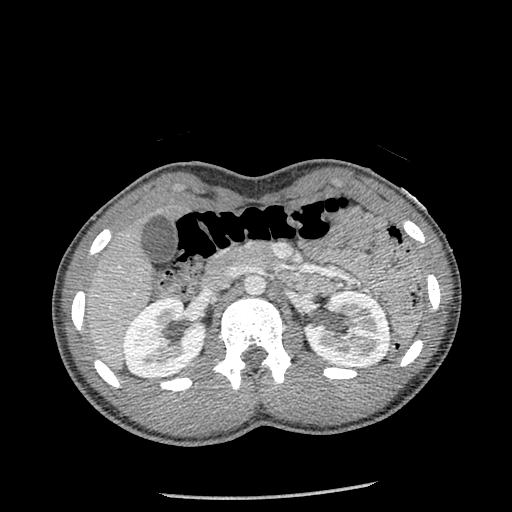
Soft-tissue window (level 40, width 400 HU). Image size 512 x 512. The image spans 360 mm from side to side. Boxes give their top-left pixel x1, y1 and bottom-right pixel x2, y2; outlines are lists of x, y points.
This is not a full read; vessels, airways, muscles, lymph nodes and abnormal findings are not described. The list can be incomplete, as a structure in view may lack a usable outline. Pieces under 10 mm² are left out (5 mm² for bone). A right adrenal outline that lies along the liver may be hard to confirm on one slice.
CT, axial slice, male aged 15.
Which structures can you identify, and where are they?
The spinal canal is at outline [250, 347, 261, 347, 265, 351, 265, 357, 260, 363, 249, 364, 242, 359, 241, 355, 243, 351]. Liver at outline [137, 219, 142, 220, 137, 229, 137, 246, 151, 266, 151, 286, 147, 300, 123, 331, 120, 341, 122, 367, 118, 370, 106, 363, 94, 347, 87, 324, 87, 301, 92, 277, 108, 246, 119, 231]; outline [173, 205, 184, 205, 187, 206, 189, 209, 175, 218, 172, 218, 166, 213, 157, 211, 162, 207]. Gallbladder: outline [156, 213, 166, 215, 173, 223, 176, 231, 177, 242, 175, 251, 172, 257, 164, 262, 153, 262, 145, 257, 142, 253, 139, 242, 142, 224, 149, 216]. The pancreas is at outline [252, 243, 262, 243, 270, 246, 273, 255, 277, 259, 277, 263, 271, 268, 240, 264, 237, 261, 238, 251, 242, 247]. Duodenum: outline [224, 250, 233, 250, 235, 252, 235, 257, 232, 262, 220, 271, 207, 271, 204, 267, 206, 261]. Small intestine: outline [296, 274, 311, 274, 330, 278, 338, 284, 339, 289, 327, 296, 319, 296, 310, 293, 296, 291, 290, 288, 283, 278, 284, 275]; outline [355, 203, 392, 222, 415, 253, 421, 277, 422, 315, 410, 338, 393, 329, 384, 306, 362, 283, 337, 266, 311, 259, 299, 245, 326, 240, 338, 218]. The large intestine is at outline [331, 193, 341, 194, 347, 203, 325, 237, 314, 241, 245, 241, 225, 247, 203, 261, 199, 285, 187, 301, 175, 295, 152, 298, 153, 267, 165, 266, 176, 256, 179, 249, 176, 220, 184, 214, 197, 209, 301, 203]; outline [394, 335, 407, 340, 407, 343, 399, 352, 391, 357, 388, 357, 391, 347, 392, 336]. The right kidney is at outline [163, 298, 176, 298, 183, 304, 182, 313, 171, 329, 178, 333, 186, 326, 201, 324, 204, 330, 203, 343, 197, 355, 173, 374, 159, 378, 139, 377, 132, 374, 126, 366, 123, 339, 135, 317, 151, 303]. Left kidney at outline [343, 291, 356, 291, 371, 297, 379, 304, 387, 318, 389, 347, 386, 354, 372, 365, 351, 367, 331, 363, 314, 352, 306, 337, 305, 328, 310, 324, 316, 324, 331, 332, 342, 332, 346, 328, 346, 319, 332, 311, 328, 305, 330, 297]. Bones: outline [79, 292, 81, 292, 84, 297, 84, 311, 81, 326, 78, 328, 72, 319, 72, 303, 75, 296]; outline [104, 230, 106, 230, 109, 233, 109, 240, 100, 250, 93, 253, 90, 250, 92, 243, 96, 237]; outline [98, 360, 105, 364, 114, 374, 119, 383, 117, 386, 108, 383, 98, 373, 94, 366, 95, 362]; outline [176, 378, 188, 378, 191, 384, 185, 389, 176, 391, 165, 389, 162, 387, 163, 382, 173, 380]; outline [248, 298, 263, 300, 276, 309, 283, 328, 281, 343, 289, 357, 289, 365, 283, 380, 277, 383, 270, 368, 263, 363, 268, 355, 267, 351, 251, 337, 240, 354, 244, 366, 240, 371, 239, 386, 235, 389, 231, 382, 215, 369, 226, 356, 226, 346, 221, 337, 222, 316, 233, 303]; outline [327, 368, 343, 368, 347, 370, 348, 369, 352, 370, 355, 374, 350, 378, 333, 379, 324, 374, 324, 371]; outline [417, 341, 421, 343, 420, 352, 412, 361, 403, 365, 401, 362, 403, 357, 409, 348]; outline [408, 221, 412, 222, 419, 228, 423, 234, 422, 241, 412, 237, 406, 232, 404, 225]; outline [429, 276, 433, 276, 436, 279, 439, 286, 439, 303, 435, 308, 430, 302, 428, 295]. Skin surface at outline [318, 158, 363, 166, 404, 189, 423, 205, 444, 234, 459, 271, 461, 306, 451, 346, 430, 379, 408, 402, 384, 419, 327, 435, 264, 426, 222, 443, 179, 447, 140, 437, 101, 414, 80, 392, 66, 370, 52, 323, 56, 273, 65, 251, 85, 222, 129, 184, 166, 164, 202, 162, 248, 176, 259, 176].